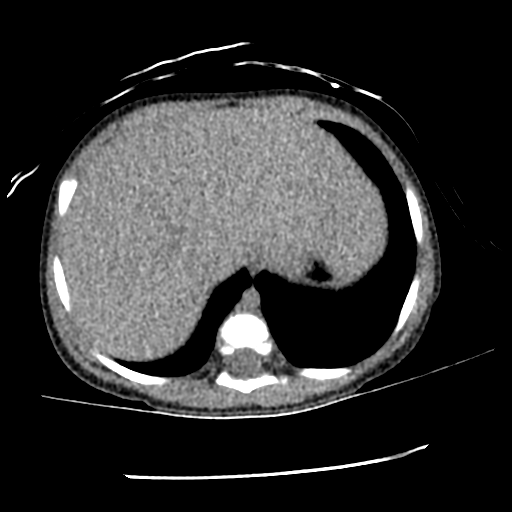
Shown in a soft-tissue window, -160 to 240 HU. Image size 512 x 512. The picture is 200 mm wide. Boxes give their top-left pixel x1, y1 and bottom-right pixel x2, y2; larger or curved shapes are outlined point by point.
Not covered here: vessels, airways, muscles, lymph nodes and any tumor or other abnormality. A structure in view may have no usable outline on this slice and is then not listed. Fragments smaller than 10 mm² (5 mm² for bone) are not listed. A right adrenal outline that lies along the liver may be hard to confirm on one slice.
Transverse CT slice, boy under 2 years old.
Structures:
- Spinal canal: x1=230 y1=350 x2=261 y2=378
- Right lung: outline [241, 270, 247, 272, 251, 281, 223, 316, 215, 330, 213, 346, 207, 358, 196, 369, 182, 375, 153, 375, 133, 369, 126, 364, 151, 364, 177, 354, 194, 337, 216, 289]
- Left lung: outline [324, 123, 340, 124, 354, 130, 371, 143, 391, 169, 407, 203, 415, 239, 415, 262, 395, 324, 372, 353, 339, 367, 302, 367, 295, 365, 278, 346, 262, 310, 262, 296, 254, 284, 256, 277, 266, 272, 290, 286, 337, 294, 351, 290, 377, 268, 390, 245, 390, 216, 380, 186]
- Esophagus: x1=246 y1=256 x2=265 y2=275
- Liver: outline [238, 106, 292, 112, 337, 139, 381, 196, 388, 226, 387, 242, 381, 255, 363, 275, 347, 286, 337, 278, 327, 257, 315, 247, 306, 252, 294, 279, 281, 274, 261, 256, 252, 255, 211, 290, 191, 335, 177, 350, 143, 361, 123, 359, 102, 351, 88, 338, 76, 318, 63, 263, 62, 229, 82, 176, 98, 151, 125, 132, 183, 114]
- Stomach: x1=298 y1=249 x2=340 y2=288
- Bones: x1=53 y1=258 x2=69 y2=309; x1=58 y1=180 x2=76 y2=214; outline [97, 354, 134, 372, 147, 376, 162, 378, 165, 381, 161, 384, 143, 384, 132, 381, 104, 364, 97, 357]; outline [223, 372, 225, 372, 232, 379, 236, 380, 247, 380, 268, 375, 273, 376, 277, 380, 277, 382, 260, 386, 245, 393, 219, 384, 216, 380]; x1=221 y1=314 x2=270 y2=354; x1=302 y1=369 x2=348 y2=380; x1=396 y1=280 x2=418 y2=330; x1=407 y1=190 x2=422 y2=240
- Skin surface: outline [262, 88, 305, 88, 346, 100, 385, 135, 413, 173, 429, 207, 439, 252, 439, 287, 421, 336, 400, 361, 352, 395, 329, 405, 289, 415, 251, 419, 180, 417, 95, 389, 75, 375, 58, 354, 46, 326, 40, 299, 42, 228, 50, 192, 62, 165, 99, 118, 129, 100, 160, 92, 215, 93]